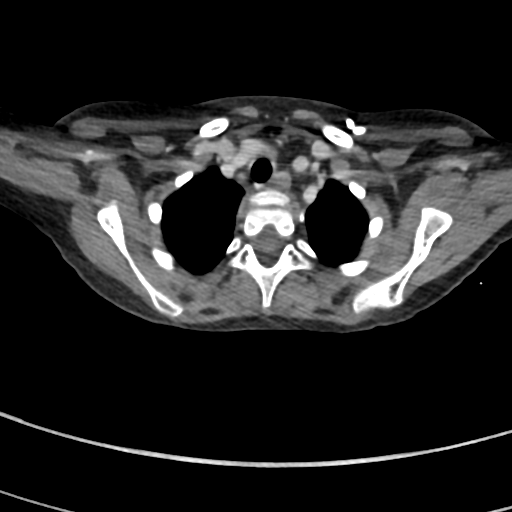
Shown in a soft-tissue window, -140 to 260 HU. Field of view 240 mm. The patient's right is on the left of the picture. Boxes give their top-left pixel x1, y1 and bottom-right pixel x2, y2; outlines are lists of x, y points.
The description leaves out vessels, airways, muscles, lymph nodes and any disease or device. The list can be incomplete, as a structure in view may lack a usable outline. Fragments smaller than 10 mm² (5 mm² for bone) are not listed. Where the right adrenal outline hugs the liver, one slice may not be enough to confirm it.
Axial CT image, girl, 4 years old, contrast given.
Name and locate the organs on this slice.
| Organ or tissue | Where |
|---|---|
| Spinal canal | x1=255 y1=229 x2=281 y2=267 |
| Right lung | outline [209, 168, 216, 168, 223, 178, 234, 182, 242, 194, 233, 217, 231, 240, 223, 255, 206, 271, 195, 273, 185, 267, 170, 250, 162, 229, 162, 215, 166, 201]; 12.7 cm² |
| Left lung | outline [330, 180, 346, 188, 367, 217, 367, 228, 355, 254, 348, 261, 334, 265, 325, 263, 312, 248, 306, 224, 308, 209]; 8.1 cm² |
| Esophagus | x1=275 y1=171 x2=290 y2=188 |
| Bones | outline [112, 204, 114, 204, 117, 208, 117, 212, 122, 225, 125, 248, 134, 265, 145, 280, 156, 291, 181, 308, 181, 311, 178, 314, 170, 316, 154, 304, 149, 292, 139, 280, 129, 260, 121, 252, 111, 236, 101, 226, 97, 215, 103, 208, 106, 208]; x1=148 y1=203 x2=161 y2=223; x1=153 y1=249 x2=172 y2=269; x1=175 y1=171 x2=192 y2=186; x1=200 y1=118 x2=227 y2=137; x1=227 y1=238 x2=239 y2=252; outline [246, 244, 249, 244, 252, 247, 257, 261, 265, 268, 271, 268, 277, 263, 284, 248, 288, 244, 291, 244, 307, 262, 308, 267, 291, 269, 286, 273, 276, 284, 272, 292, 269, 305, 264, 306, 262, 289, 254, 277, 245, 269, 236, 267, 232, 264, 232, 260]; x1=244 y1=209 x2=293 y2=236; x1=252 y1=191 x2=287 y2=204; x1=298 y1=240 x2=315 y2=257; x1=323 y1=126 x2=352 y2=148; x1=341 y1=260 x2=367 y2=276; x1=349 y1=182 x2=365 y2=198; outline [423, 208, 433, 208, 448, 214, 451, 217, 449, 227, 435, 238, 424, 260, 409, 275, 403, 287, 399, 303, 389, 306, 368, 306, 356, 311, 354, 309, 354, 301, 362, 291, 392, 276, 410, 260, 414, 252, 416, 231, 421, 221]; x1=369 y1=217 x2=382 y2=237 |
| Skin surface | outline [240, 95, 300, 97, 360, 110, 441, 110, 461, 116, 496, 136, 510, 139, 510, 242, 493, 252, 443, 298, 398, 323, 347, 333, 199, 331, 147, 321, 110, 303, 77, 275, 39, 230, 1, 208, 1, 108, 46, 122, 96, 102, 150, 100, 191, 103] |